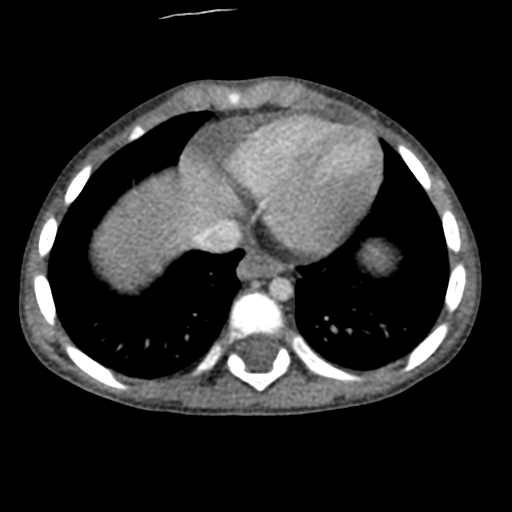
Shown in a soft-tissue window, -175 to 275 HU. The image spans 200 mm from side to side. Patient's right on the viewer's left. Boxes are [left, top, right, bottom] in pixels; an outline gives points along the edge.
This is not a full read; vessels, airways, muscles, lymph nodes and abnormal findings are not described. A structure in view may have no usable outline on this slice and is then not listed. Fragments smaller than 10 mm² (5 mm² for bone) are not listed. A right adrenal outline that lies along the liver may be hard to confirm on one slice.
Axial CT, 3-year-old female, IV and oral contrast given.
Outlined structures:
| Structure | Location |
|---|---|
| Right lung | outline 191,112 208,112 210,115 186,141 175,161 134,178 108,205 91,228 85,244 85,268 106,290 128,300 142,297 189,252 228,254 235,251 237,290 217,336 198,357 171,373 153,377 128,375 90,356 67,332 56,311 48,278 50,254 68,210 93,174 118,151 157,126 |
| Liver | outline 175,167 203,170 219,189 226,212 172,258 143,288 133,292 117,289 104,279 96,263 92,248 96,228 129,191 |
| Heart | outline 293,115 324,116 355,124 375,138 382,159 380,181 373,199 348,235 328,251 302,259 279,256 253,241 240,223 229,194 232,159 243,140 261,126 |
| Vertebral canal | [242, 339, 275, 369] |
| Esophagus | [242, 255, 275, 277] |
| Left lung | outline 385,143 418,182 439,219 447,255 447,285 433,324 414,346 377,367 356,369 328,359 304,337 296,323 296,286 302,278 299,268 327,259 351,240 353,246 348,262 351,287 369,280 392,279 403,269 409,254 393,240 376,232 354,238 371,213 385,179 with a hole 331,323 349,326 354,332 350,336 344,332 334,335 328,328 |
| Spleen | [362, 239, 394, 274] |
| Bone | [35, 276, 54, 323]; [39, 219, 56, 254]; [65, 167, 89, 201]; outline 69,347 78,350 106,369 111,377 122,387 117,388 108,385 85,372 76,364 70,356 68,352; [130, 126, 141, 139]; [199, 346, 219, 369]; outline 282,349 286,351 289,359 289,362 285,370 260,390 249,382 234,374 228,364 230,356 235,355 243,362 244,370 247,373 266,374 273,369 273,363; [230, 94, 238, 102]; [231, 293, 281, 336]; outline 295,337 300,338 311,352 319,359 333,368 346,374 348,377 344,379 330,377 310,369 294,348 293,341; [400, 147, 430, 187]; [407, 326, 445, 369]; [443, 212, 460, 249]; [446, 267, 465, 308] |
| Body surface (skin) | outline 258,76 301,78 356,96 396,122 435,161 465,213 481,268 479,305 461,348 440,369 400,393 363,405 301,415 184,415 140,409 81,389 51,371 34,354 26,340 18,309 18,292 30,233 60,173 103,130 133,108 171,88 198,80 |